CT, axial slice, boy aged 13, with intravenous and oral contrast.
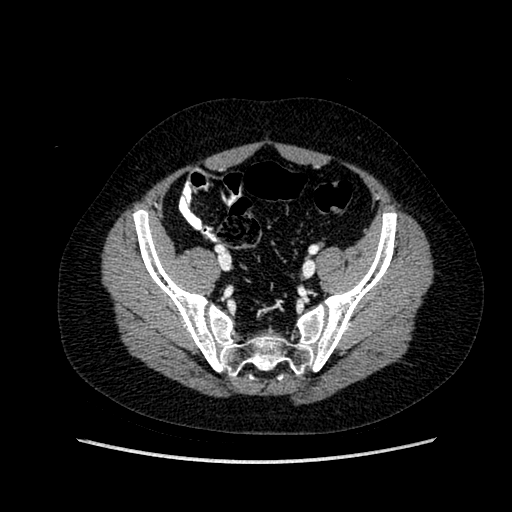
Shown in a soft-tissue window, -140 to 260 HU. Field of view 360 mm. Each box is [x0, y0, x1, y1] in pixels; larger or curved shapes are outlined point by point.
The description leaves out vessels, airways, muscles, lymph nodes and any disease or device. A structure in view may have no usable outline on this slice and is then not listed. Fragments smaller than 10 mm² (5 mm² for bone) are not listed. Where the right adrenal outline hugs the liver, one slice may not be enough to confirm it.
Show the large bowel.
At [216, 194, 261, 248]; [242, 159, 308, 201]; [310, 177, 354, 215].
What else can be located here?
Small bowel: outline 194,168 198,168 203,171 207,177 209,187 207,190 201,189 195,193 193,212 197,217 201,219 204,224 213,227 213,235 217,242 212,241 197,230 187,220 179,209 179,199 186,178 189,172; [222, 170, 241, 204]
Bone: outline 138,210 147,212 154,248 169,278 184,291 202,295 207,301 203,317 218,361 223,346 211,328 209,309 212,305 231,321 229,336 234,341 249,340 272,330 299,344 302,337 297,325 299,319 321,305 324,314 320,334 314,342 307,344 312,350 311,364 307,362 297,374 286,359 268,369 246,361 235,375 230,375 226,367 221,371 215,370 193,340 173,300 154,281 145,266 133,215; [249, 375, 254, 379]; outline 385,213 396,215 394,246 389,265 383,275 359,300 349,317 349,324 336,346 323,365 317,371 314,371 312,368 318,354 318,343 328,325 329,307 325,300 330,296 351,290 368,272 375,258 381,233 382,216
Body surface (skin): outline 294,97 330,100 372,120 414,160 459,220 472,242 483,277 481,321 467,356 446,382 408,409 377,423 337,433 250,436 207,431 150,419 120,406 76,373 62,347 56,293 60,261 74,227 128,151 150,129 172,114 194,104 221,98 276,100